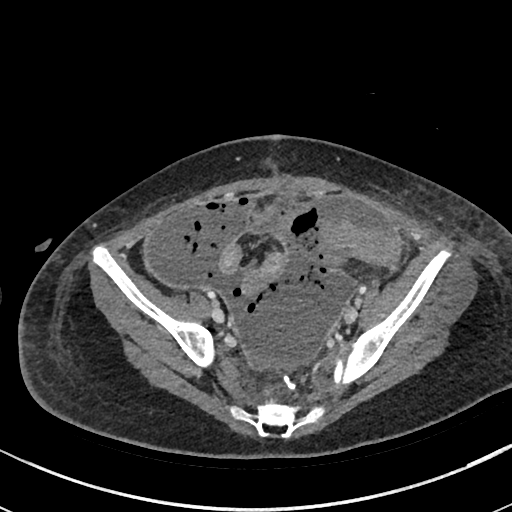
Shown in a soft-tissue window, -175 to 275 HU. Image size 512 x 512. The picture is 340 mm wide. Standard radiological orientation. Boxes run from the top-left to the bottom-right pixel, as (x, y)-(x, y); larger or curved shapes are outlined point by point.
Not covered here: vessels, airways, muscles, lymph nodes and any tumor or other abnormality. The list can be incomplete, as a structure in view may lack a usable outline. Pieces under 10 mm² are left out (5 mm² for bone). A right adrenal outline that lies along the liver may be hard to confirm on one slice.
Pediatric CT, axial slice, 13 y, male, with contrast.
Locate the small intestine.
Outline (232, 244) (239, 244) (242, 253) (241, 259) (236, 270) (232, 274) (227, 274) (221, 268) (221, 259) (226, 249); outline (273, 252) (281, 252) (286, 257) (285, 266) (282, 272) (272, 282) (257, 293) (252, 295) (247, 294) (242, 287) (242, 280) (245, 273) (250, 268) (261, 264) (264, 261) (265, 257).
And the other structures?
Bones: outline (97, 247) (107, 250) (141, 294) (156, 307) (177, 321) (199, 324) (209, 332) (212, 338) (213, 357) (207, 365) (198, 365) (158, 321) (140, 309) (121, 290) (113, 279) (94, 261) (93, 252); outline (266, 404) (277, 404) (294, 408) (295, 410) (293, 412) (292, 422) (294, 426) (302, 421) (314, 409) (321, 408) (323, 411) (314, 421) (304, 423) (298, 426) (287, 437) (282, 436) (282, 434) (284, 434) (288, 429) (287, 424) (279, 425) (263, 422) (261, 424) (261, 428) (266, 434) (263, 436) (260, 435) (257, 428) (252, 423) (236, 417) (231, 411) (232, 408) (236, 408) (235, 411) (239, 415) (239, 412) (242, 410) (249, 415) (248, 417) (251, 420) (257, 423) (257, 417) (259, 414) (258, 407) (264, 406); outline (443, 250) (449, 255) (420, 302) (391, 337) (375, 363) (349, 382) (344, 383) (342, 378) (336, 382) (334, 372) (338, 361) (341, 361) (343, 373) (354, 348) (353, 345) (358, 338) (381, 323) (400, 304) (425, 267)
Skin surface: outline (268, 134) (314, 138) (370, 154) (447, 188) (510, 230) (511, 389) (410, 435) (310, 459) (233, 461) (162, 453) (90, 433) (43, 409) (22, 377) (18, 324) (28, 289) (48, 250) (104, 205) (173, 162) (223, 142)